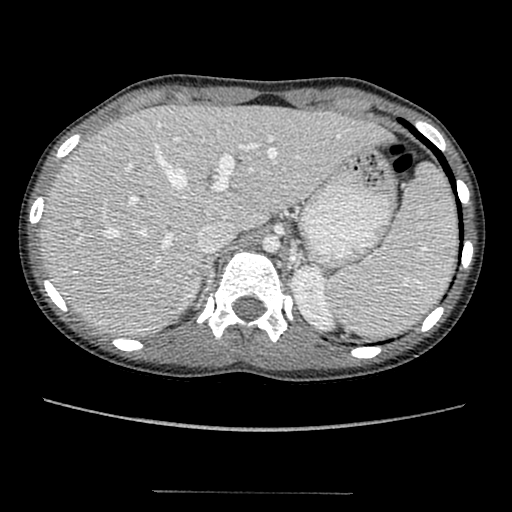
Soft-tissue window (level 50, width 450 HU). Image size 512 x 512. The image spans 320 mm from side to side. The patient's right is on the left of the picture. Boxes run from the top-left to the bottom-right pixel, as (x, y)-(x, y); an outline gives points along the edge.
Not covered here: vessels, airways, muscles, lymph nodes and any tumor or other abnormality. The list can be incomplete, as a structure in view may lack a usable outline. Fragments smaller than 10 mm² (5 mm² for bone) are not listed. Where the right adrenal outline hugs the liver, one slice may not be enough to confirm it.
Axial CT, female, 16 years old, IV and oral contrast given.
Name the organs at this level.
Vertebral canal, left lung, liver, spleen, stomach, large bowel, right adrenal, left adrenal, right kidney and left kidney.
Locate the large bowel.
Outline (396, 143) (407, 144) (415, 155) (415, 163) (409, 171) (407, 178) (403, 180) (397, 178) (389, 156) (388, 146).
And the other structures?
Vertebral canal: outline (243, 296) (254, 296) (262, 301) (264, 305) (264, 311) (256, 319) (245, 320) (235, 313) (233, 305) (236, 300)
Left lung: outline (408, 126) (416, 130) (440, 152) (450, 170) (453, 180) (452, 181) (447, 175) (436, 154) (421, 139) (418, 138) (409, 129)
Liver: outline (166, 105) (268, 106) (328, 112) (377, 124) (391, 132) (396, 140) (355, 153) (302, 199) (211, 251) (178, 290) (173, 323) (144, 335) (109, 335) (84, 321) (52, 282) (40, 247) (44, 209) (61, 168) (86, 141) (121, 118)
Spleen: outline (423, 162) (432, 163) (441, 173) (454, 206) (456, 251) (449, 281) (430, 310) (408, 328) (387, 336) (363, 337) (343, 326) (332, 313) (326, 293) (328, 280) (333, 273) (363, 261) (379, 248) (392, 228) (415, 168)
Stomach: outline (370, 149) (385, 157) (393, 175) (396, 202) (391, 222) (380, 242) (364, 257) (342, 267) (321, 269) (313, 264) (302, 246) (299, 234) (302, 208) (330, 175)
Right adrenal: outline (209, 256) (215, 257) (213, 262) (215, 273) (214, 278) (200, 307) (198, 309) (194, 309) (206, 283) (206, 276) (203, 272) (200, 271) (200, 268) (206, 263)
Left adrenal: outline (292, 237) (298, 249) (304, 257) (305, 261) (302, 262) (296, 257) (292, 262) (290, 271) (288, 272) (288, 259) (291, 249) (290, 239)
Right kidney: outline (198, 276) (200, 277) (200, 288) (197, 295) (187, 309) (178, 313) (176, 311) (176, 304) (183, 288) (189, 281)
Left kidney: outline (303, 265) (309, 265) (318, 269) (322, 275) (325, 301) (335, 322) (335, 327) (332, 330) (324, 330) (311, 325) (302, 316) (296, 305) (291, 290) (291, 279) (294, 272)
Bone: outline (39, 197) (43, 200) (43, 210) (41, 213) (41, 217) (36, 222) (32, 223) (30, 221) (30, 210) (33, 203); outline (45, 280) (49, 281) (65, 302) (65, 311) (58, 307) (47, 294) (44, 286); outline (76, 134) (79, 136) (79, 138) (75, 146) (66, 155) (58, 157) (57, 153) (60, 146) (67, 139); outline (119, 338) (136, 340) (142, 346) (136, 350) (121, 350) (113, 343) (115, 339); outline (241, 252) (266, 257) (277, 274) (281, 292) (292, 300) (291, 319) (284, 307) (281, 307) (280, 312) (286, 328) (274, 342) (264, 329) (256, 324) (248, 325) (267, 310) (265, 303) (253, 292) (237, 297) (231, 305) (234, 313) (244, 323) (229, 324) (218, 338) (214, 335) (208, 318) (201, 323) (197, 321) (207, 299) (220, 286) (229, 261); outline (358, 347) (378, 347) (380, 351) (373, 357) (359, 358) (352, 355) (351, 353) (353, 349); outline (417, 122) (424, 122) (436, 129) (443, 138) (445, 148) (443, 150) (439, 148) (420, 131) (416, 126); outline (438, 307) (441, 307) (443, 309) (439, 319) (429, 329) (422, 331) (421, 327) (423, 321) (429, 314); (457, 180)-(469, 203); (461, 241)-(472, 267)
Body surface (skin): outline (168, 74) (245, 80) (351, 77) (389, 90) (436, 118) (471, 167) (481, 197) (485, 224) (483, 257) (475, 287) (463, 312) (445, 335) (419, 357) (388, 371) (330, 383) (294, 383) (243, 372) (210, 377) (155, 377) (100, 359) (71, 341) (38, 306) (22, 270) (18, 222) (28, 182) (47, 146) (71, 123) (127, 86)